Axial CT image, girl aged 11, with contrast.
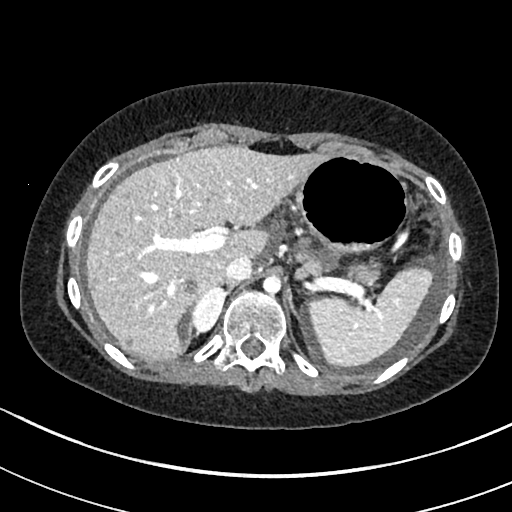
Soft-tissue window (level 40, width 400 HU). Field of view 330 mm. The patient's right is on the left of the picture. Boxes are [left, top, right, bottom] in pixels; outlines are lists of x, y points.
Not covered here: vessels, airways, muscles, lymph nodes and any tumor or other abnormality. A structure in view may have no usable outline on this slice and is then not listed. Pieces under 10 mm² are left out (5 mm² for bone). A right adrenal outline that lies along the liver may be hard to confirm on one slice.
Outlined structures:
Spinal canal: [242, 338, 262, 356]. The liver is at outline 216,146 240,146 278,156 324,154 328,157 317,163 254,227 269,235 259,254 253,258 236,257 231,260 225,267 224,283 201,294 182,314 176,330 180,347 178,354 162,360 135,357 121,346 103,323 94,304 87,273 87,250 94,224 109,196 132,172 169,162 192,150. The spleen is at outline 412,265 426,268 432,280 399,338 386,351 366,363 346,367 330,364 312,329 309,305 322,298 338,297 356,310 371,312 379,294 392,278. The stomach is at outline 339,155 372,160 395,172 405,184 408,210 404,224 390,239 370,251 342,253 337,267 325,272 324,263 318,255 324,245 311,233 302,217 299,192 308,174 319,163. The pancreas is at [293, 251, 323, 281]; [347, 262, 381, 285]. The right adrenal gland is at [226, 280, 235, 291]. Left adrenal gland at outline 289,289 291,292 291,302 299,315 300,322 294,314 288,300. The right kidney is at [193, 288, 225, 331]. Skeleton: [67, 216, 82, 246]; [68, 278, 80, 307]; outline 110,163 117,164 116,170 102,184 95,187 93,185 93,180 96,173 103,166; outline 106,344 110,344 120,351 132,365 132,367 126,367 116,361 106,351; outline 216,335 220,337 222,341 221,345 205,359 197,362 194,359 194,356; outline 250,292 271,297 283,314 285,331 279,342 278,355 284,363 286,372 281,376 276,374 274,367 268,365 260,365 250,371 245,366 235,363 221,370 214,362 226,346 223,328 224,316 228,308 235,299 with a hole 251,335 259,338 266,346 265,350 252,360 240,349 241,343; outline 295,354 302,357 310,364 317,371 317,374 315,376 310,376 303,372 295,360; outline 404,358 406,358 407,360 400,370 383,381 377,383 375,382 379,376 390,366; outline 427,177 434,179 441,186 445,196 444,203 438,201 428,189 426,183; outline 450,295 453,296 455,301 454,306 449,316 444,321 441,322 439,319 441,310 444,302; [449, 233, 461, 259]. Outer skin contour: outline 212,82 303,84 370,96 417,116 454,148 471,172 483,198 493,232 499,273 495,332 485,357 468,377 428,401 370,421 311,429 233,429 186,423 133,409 65,378 36,354 22,326 20,278 32,224 54,176 88,134 126,106 165,90.